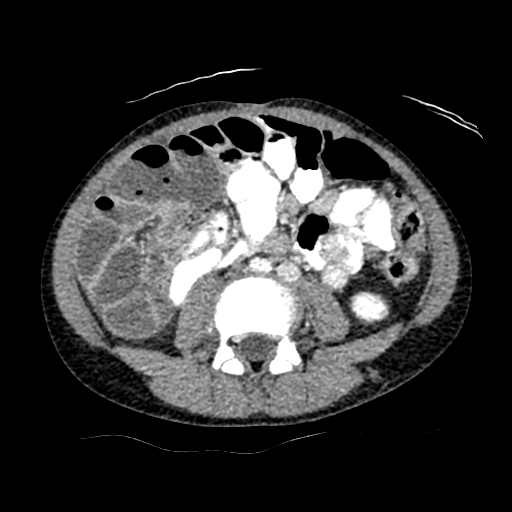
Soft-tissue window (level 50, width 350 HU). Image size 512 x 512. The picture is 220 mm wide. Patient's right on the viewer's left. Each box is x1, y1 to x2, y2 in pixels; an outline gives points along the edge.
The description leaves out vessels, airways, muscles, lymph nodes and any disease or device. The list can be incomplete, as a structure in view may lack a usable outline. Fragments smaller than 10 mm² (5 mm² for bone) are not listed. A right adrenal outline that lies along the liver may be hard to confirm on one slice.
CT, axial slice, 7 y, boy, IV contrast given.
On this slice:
Small intestine: outline [241, 114, 275, 115, 318, 128, 321, 136, 318, 164, 323, 181, 328, 186, 377, 184, 380, 195, 389, 206, 393, 247, 372, 256, 357, 276, 341, 289, 322, 283, 310, 261, 298, 253, 251, 255, 200, 275, 191, 285, 183, 306, 178, 308, 170, 299, 172, 272, 162, 257, 184, 229, 190, 214, 206, 211, 220, 201, 226, 180, 218, 156, 189, 130]; 44.9 cm²
Large intestine: outline [178, 133, 196, 138, 212, 152, 223, 172, 221, 192, 212, 205, 185, 215, 181, 229, 167, 242, 159, 258, 169, 273, 167, 299, 173, 315, 168, 324, 148, 338, 121, 338, 112, 334, 100, 321, 78, 280, 74, 257, 79, 229, 96, 192, 125, 158, 140, 148] with a hole [158, 214, 160, 223, 146, 241, 146, 253, 142, 255, 138, 246, 126, 238]; outline [323, 129, 330, 129, 340, 135, 359, 140, 371, 147, 389, 165, 391, 170, 389, 175, 385, 179, 376, 182, 341, 181, 336, 184, 327, 182, 322, 173, 320, 163]; outline [387, 181, 398, 184, 417, 201, 430, 247, 430, 252, 421, 257, 418, 274, 399, 287, 393, 286, 380, 268, 380, 261, 384, 254, 396, 248, 392, 225, 392, 206, 381, 191, 382, 185]; 44.4 cm²
Left kidney: x1=350 y1=290 x2=389 y2=321; 1.7 cm²
Bones: outline [248, 278, 273, 280, 286, 289, 292, 298, 289, 307, 291, 318, 285, 334, 293, 343, 300, 361, 292, 364, 288, 371, 273, 373, 270, 370, 270, 363, 277, 355, 278, 345, 283, 337, 261, 331, 231, 335, 225, 341, 242, 365, 241, 373, 229, 373, 220, 366, 217, 369, 213, 366, 221, 344, 221, 334, 214, 319, 216, 306, 221, 294, 230, 284]
Skin surface: outline [284, 99, 320, 102, 353, 117, 406, 156, 443, 198, 463, 233, 471, 264, 469, 304, 456, 337, 434, 362, 399, 387, 337, 415, 304, 424, 249, 427, 190, 425, 143, 414, 97, 394, 70, 371, 58, 354, 42, 308, 42, 259, 50, 230, 61, 208, 109, 149, 162, 112, 199, 102, 263, 104]